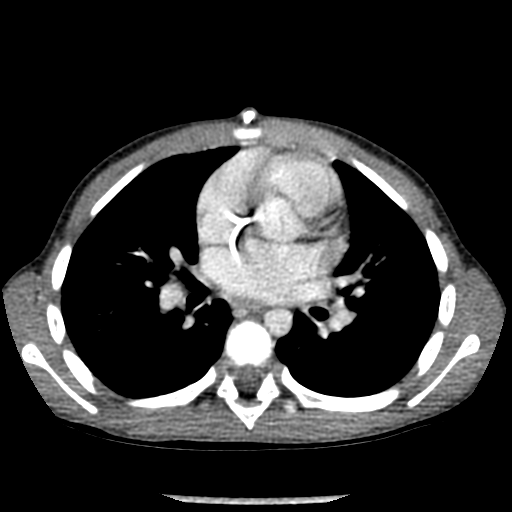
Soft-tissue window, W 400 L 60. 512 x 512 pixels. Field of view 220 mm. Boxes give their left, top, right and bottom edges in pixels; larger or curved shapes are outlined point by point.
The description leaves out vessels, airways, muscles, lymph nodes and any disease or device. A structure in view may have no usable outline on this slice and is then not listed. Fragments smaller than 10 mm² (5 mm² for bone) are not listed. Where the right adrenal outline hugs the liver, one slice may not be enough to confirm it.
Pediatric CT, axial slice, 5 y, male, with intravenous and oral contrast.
Outlined structures:
Spinal canal: left=235, top=366, right=263, bottom=390
Right lung: outline (227, 147) (236, 150) (209, 174) (195, 201) (197, 260) (190, 263) (177, 246) (171, 245) (167, 254) (173, 266) (166, 271) (166, 278) (157, 287) (159, 312) (167, 314) (180, 310) (183, 330) (194, 325) (196, 313) (202, 307) (209, 306) (214, 300) (226, 303) (231, 321) (221, 352) (198, 379) (173, 391) (146, 397) (122, 395) (94, 374) (66, 329) (62, 313) (62, 285) (74, 246) (100, 211) (154, 164) (180, 154) with a hole (138, 247) (149, 254) (153, 260) (150, 263) (129, 253); left=180, top=271, right=206, bottom=308
Left lung: outline (336, 161) (363, 175) (414, 223) (435, 266) (439, 290) (433, 326) (410, 368) (393, 384) (367, 395) (331, 395) (311, 389) (294, 378) (276, 353) (277, 342) (292, 329) (298, 312) (315, 326) (317, 336) (323, 340) (352, 323) (358, 314) (348, 305) (342, 291) (349, 288) (350, 296) (360, 298) (370, 280) (364, 274) (364, 267) (372, 260) (372, 253) (353, 271) (335, 272) (350, 248) (352, 234) (348, 199) (335, 167); left=310, top=308, right=327, bottom=319
Heart: outline (255, 146) (317, 154) (327, 161) (339, 180) (346, 206) (348, 244) (330, 273) (337, 284) (318, 300) (302, 305) (271, 306) (230, 297) (213, 289) (195, 271) (199, 259) (196, 208) (200, 193) (221, 165) (240, 151)
Esophagus: left=234, top=302, right=264, bottom=317
Bones: outline (28, 343) (32, 343) (39, 350) (47, 364) (70, 389) (96, 408) (97, 410) (94, 413) (91, 413) (69, 395) (47, 370) (39, 365) (28, 363) (24, 359) (22, 349); left=46, top=305, right=64, bottom=343; left=51, top=246, right=70, bottom=288; outline (65, 351) (70, 351) (74, 354) (87, 368) (92, 378) (91, 384) (94, 390) (93, 391) (87, 390) (73, 375) (64, 359) (63, 354); outline (140, 165) (142, 166) (140, 171) (99, 210) (93, 214) (91, 210) (95, 203) (128, 172); outline (212, 367) (215, 372) (214, 380) (186, 404) (162, 406) (156, 408) (138, 406) (135, 404) (135, 402) (139, 400) (154, 398) (181, 390) (200, 380); outline (269, 375) (271, 375) (278, 393) (270, 400) (265, 409) (255, 419) (252, 427) (248, 428) (229, 406) (226, 398) (218, 394) (218, 389) (226, 377) (232, 377) (231, 381) (237, 392) (237, 397) (233, 401) (244, 408) (259, 406) (262, 401) (258, 399) (257, 393) (263, 381); left=226, top=320, right=272, bottom=365; left=234, top=128, right=260, bottom=138; outline (285, 367) (297, 383) (313, 392) (326, 396) (359, 398) (390, 390) (395, 390) (397, 393) (390, 403) (370, 411) (342, 412) (330, 411) (320, 407) (307, 407) (304, 406) (299, 398) (282, 382) (281, 374); outline (354, 161) (363, 164) (375, 172) (405, 200) (407, 205) (404, 208) (394, 201) (372, 180) (366, 176) (356, 166); outline (471, 334) (476, 335) (479, 340) (479, 346) (477, 350) (472, 354) (460, 358) (433, 389) (428, 392) (418, 403) (412, 406) (408, 405) (408, 402) (411, 399) (423, 391) (444, 370) (456, 354) (463, 341); outline (438, 332) (440, 332) (443, 336) (439, 351) (429, 368) (424, 373) (421, 374) (419, 372) (420, 355) (426, 344); left=426, top=231, right=447, bottom=270; left=439, top=285, right=455, bottom=324
Skin surface: outline (248, 110) (326, 122) (352, 131) (400, 158) (435, 193) (460, 238) (492, 279) (504, 305) (501, 326) (485, 368) (469, 394) (457, 405) (429, 419) (360, 439) (307, 444) (194, 443) (149, 442) (111, 435) (61, 417) (42, 396) (18, 350) (1, 303) (2, 287) (41, 249) (75, 187) (107, 156) (141, 136) (169, 126)